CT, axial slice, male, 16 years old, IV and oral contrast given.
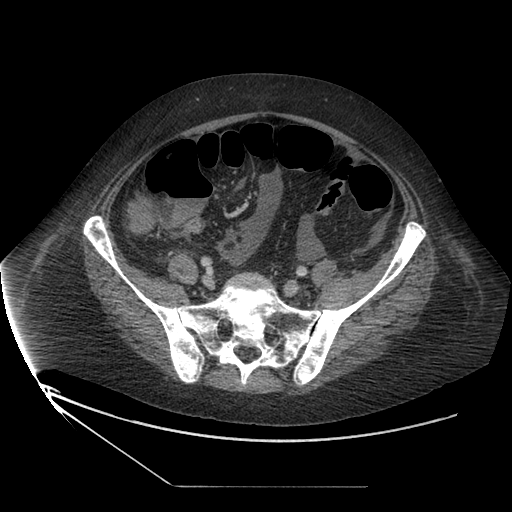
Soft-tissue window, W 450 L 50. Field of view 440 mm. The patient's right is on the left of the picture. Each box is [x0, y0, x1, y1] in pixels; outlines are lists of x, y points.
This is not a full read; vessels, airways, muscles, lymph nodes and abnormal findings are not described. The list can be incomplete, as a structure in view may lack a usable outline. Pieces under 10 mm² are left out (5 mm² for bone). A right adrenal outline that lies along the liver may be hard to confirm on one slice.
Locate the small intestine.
Outline 159,205 167,212 169,225 172,227 179,227 200,213 202,213 205,217 206,226 203,231 196,235 183,237 168,236 160,232 156,228 158,222 156,207; outline 254,120 268,120 273,123 273,158 271,161 261,162 247,153 244,164 234,171 227,168 220,161 212,170 206,170 202,167 199,146 200,136 204,132 215,131 220,133 227,128 237,130 245,123.
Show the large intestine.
Outline 190,135 197,138 197,164 214,185 207,203 193,216 173,225 172,211 156,201 153,204 155,221 152,228 143,233 130,231 124,221 124,209 134,188 141,182 144,162 162,146; outline 283,122 297,122 314,126 331,135 335,142 333,153 328,163 322,169 316,172 305,173 286,170 277,164 275,156 275,130; outline 344,156 350,156 357,164 365,162 376,164 387,172 393,183 394,193 391,203 385,209 372,213 361,212 345,185 335,208 329,214 316,215 314,213 314,207 320,192 327,183 329,173.
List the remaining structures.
- Bones: outline 93,216 101,218 123,275 154,303 170,308 198,306 213,301 223,292 228,280 232,280 229,285 234,289 272,290 283,303 299,310 344,308 361,299 382,278 410,218 425,234 401,271 341,323 321,369 309,381 299,384 294,379 294,371 305,350 303,345 296,356 284,365 259,365 242,383 240,370 235,364 221,363 217,355 199,342 196,345 203,356 203,370 194,381 186,382 174,368 168,338 159,318 85,235 84,225 with a hole 220,316 229,318 238,328 217,348 212,339 223,336 216,321 with a hole 267,324 281,338 272,346 263,340 263,329 with a hole 242,340 257,346 262,355 249,364 242,363 233,352
- Skin surface: outline 250,72 306,76 347,88 381,108 418,144 471,230 510,281 497,339 489,359 480,369 414,401 378,413 330,425 285,430 183,417 75,377 61,373 36,375 30,369 16,342 2,301 1,258 45,216 108,137 143,106 196,80